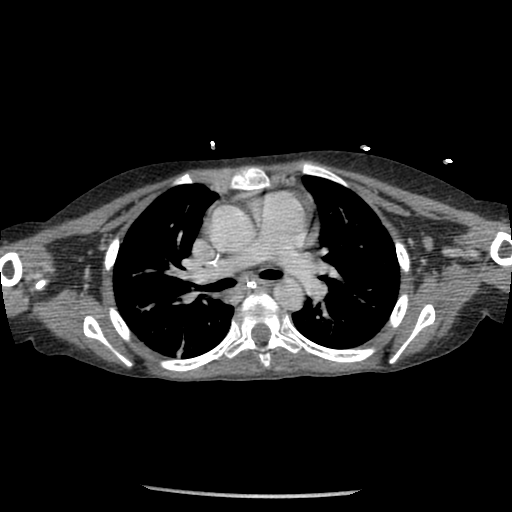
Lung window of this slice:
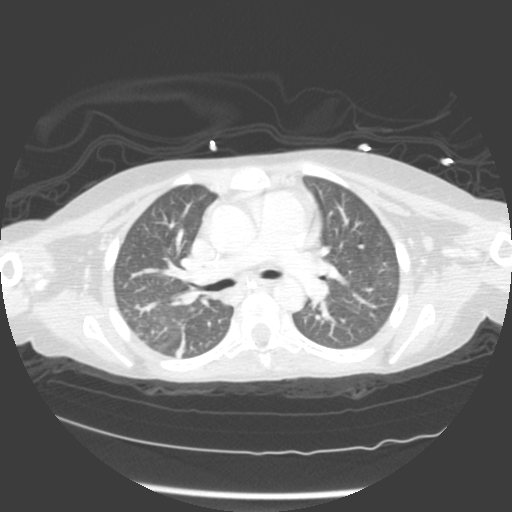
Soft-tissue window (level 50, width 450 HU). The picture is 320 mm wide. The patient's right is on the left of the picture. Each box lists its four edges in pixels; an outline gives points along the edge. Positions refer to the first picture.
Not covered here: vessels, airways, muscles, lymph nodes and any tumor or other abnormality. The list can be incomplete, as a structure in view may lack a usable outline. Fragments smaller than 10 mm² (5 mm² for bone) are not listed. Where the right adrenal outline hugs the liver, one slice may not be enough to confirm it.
Axial CT image, boy, 12 years old, with intravenous and oral contrast.
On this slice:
Spinal canal at left=252, top=323, right=270, bottom=341. The right lung is at outline (183, 184) (201, 184) (214, 192) (216, 198) (201, 218) (189, 254) (180, 260) (178, 266) (169, 261) (163, 271) (191, 284) (189, 290) (180, 294) (173, 303) (190, 304) (202, 295) (204, 304) (207, 303) (206, 298) (212, 298) (233, 308) (223, 338) (207, 351) (192, 357) (183, 356) (183, 341) (171, 356) (156, 351) (140, 339) (118, 308) (113, 281) (120, 246) (132, 224) (160, 195); 48.1 cm². The left lung is at outline (306, 176) (329, 180) (356, 194) (378, 218) (395, 249) (399, 285) (393, 307) (373, 336) (352, 347) (328, 347) (317, 343) (301, 333) (292, 318) (310, 301) (312, 307) (319, 307) (322, 318) (330, 319) (325, 300) (329, 292) (327, 281) (332, 278) (344, 282) (336, 268) (325, 259) (330, 249) (320, 242) (320, 213) (313, 195) (304, 184); 42.7 cm². Esophagus: left=239, top=277, right=269, bottom=292; 1.4 cm². Bones at outline (9, 252) (14, 252) (17, 254) (22, 266) (22, 272) (20, 278) (16, 283) (11, 286) (4, 286) (2, 284) (1, 279) (2, 276) (3, 275) (7, 279) (11, 279) (14, 275) (15, 270) (13, 262) (10, 259) (3, 264) (1, 269) (1, 257); outline (87, 316) (91, 316) (97, 322) (104, 338) (111, 347) (110, 348) (100, 340) (89, 337) (84, 333) (83, 323) (84, 319); left=105, top=240, right=118, bottom=269; outline (110, 309) (115, 310) (126, 325) (128, 330) (127, 339) (123, 338) (118, 333) (112, 323) (110, 317); outline (113, 350) (124, 357) (131, 364) (127, 365) (117, 356); outline (261, 294) (266, 294) (276, 303) (277, 308) (274, 313) (280, 329) (283, 319) (287, 316) (292, 326) (302, 336) (319, 346) (333, 350) (371, 349) (373, 351) (359, 361) (338, 362) (311, 353) (299, 345) (295, 352) (282, 346) (270, 348) (268, 347) (270, 328) (259, 320) (250, 331) (255, 346) (253, 348) (243, 349) (231, 357) (222, 353) (215, 359) (184, 371) (171, 370) (162, 365) (165, 361) (186, 360) (209, 352) (226, 337) (233, 321) (239, 329) (240, 337) (246, 315) (242, 309) (244, 301) (251, 295); left=176, top=174, right=191, bottom=183; left=232, top=168, right=269, bottom=189; left=260, top=354, right=269, bottom=365; outline (305, 164) (322, 168) (341, 179) (345, 184) (331, 179) (329, 177) (312, 173) (306, 173) (303, 170); outline (428, 304) (430, 304) (433, 307) (435, 313) (433, 322) (423, 327) (411, 339) (397, 358) (393, 362) (390, 362) (390, 360) (411, 335) (421, 311); outline (403, 295) (407, 297) (407, 306) (401, 321) (395, 327) (391, 322) (391, 315) (398, 300); left=396, top=243, right=409, bottom=271; outline (501, 231) (508, 234) (510, 238) (510, 243) (507, 240) (503, 240) (497, 250) (497, 254) (500, 258) (503, 259) (510, 257) (510, 264) (506, 266) (496, 262) (490, 254) (490, 246) (498, 232). The skin surface is at outline (312, 150) (371, 152) (425, 172) (476, 198) (502, 206) (510, 215) (511, 229) (510, 297) (502, 314) (482, 322) (451, 351) (404, 369) (246, 381) (174, 381) (121, 375) (71, 357) (44, 353) (14, 334) (1, 298) (2, 230) (22, 222) (48, 218) (98, 184) (141, 166).